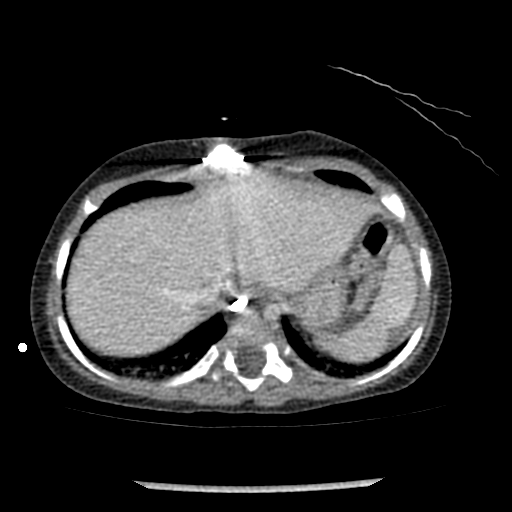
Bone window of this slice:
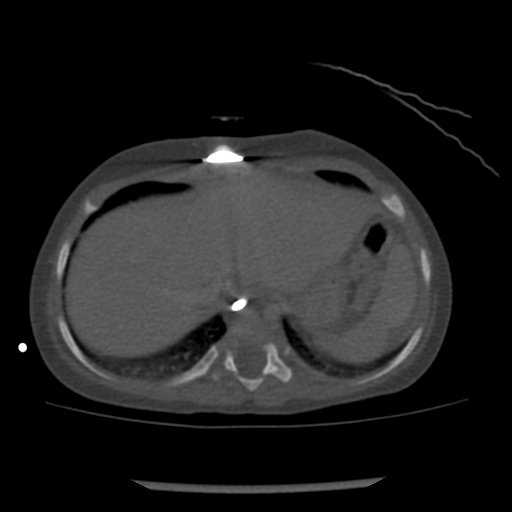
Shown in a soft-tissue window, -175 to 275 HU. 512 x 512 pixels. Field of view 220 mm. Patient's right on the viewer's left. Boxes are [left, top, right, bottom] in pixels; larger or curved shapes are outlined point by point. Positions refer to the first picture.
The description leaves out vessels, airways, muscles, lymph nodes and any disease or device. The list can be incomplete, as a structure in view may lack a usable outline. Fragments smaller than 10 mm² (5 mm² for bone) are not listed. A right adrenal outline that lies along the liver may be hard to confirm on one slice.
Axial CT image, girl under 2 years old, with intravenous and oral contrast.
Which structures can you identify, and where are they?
Liver: outline 268,174 303,178 365,196 377,202 381,209 367,220 343,256 296,289 278,288 234,274 209,276 204,283 209,310 159,349 138,355 114,356 93,348 81,337 68,310 67,280 80,245 100,220 127,206 192,194 235,178; about 61.5 cm² on this slice
Right lung: outline 140,182 162,182 165,184 186,185 188,187 182,191 174,193 153,194 118,205 97,216 87,225 87,222 102,207 109,197 127,186; outline 215,316 219,316 221,318 225,325 225,331 201,355 191,357 189,351 171,351 173,347 178,345 192,331; about 4.2 cm² on this slice
Esophagus: [223, 291, 256, 316]; about 1.2 cm² on this slice
Spinal canal: [234, 343, 267, 377]
Left lung: outline 284,319 288,321 300,335 305,344 313,352 316,359 315,363 311,363 305,360 289,343 284,331; outline 321,170 334,170 339,172 345,172 361,181 366,188 364,190 354,187 345,187 337,183 331,183 319,176 318,172; about 2.1 cm² on this slice
Stomach: outline 336,262 339,262 343,267 345,284 343,315 340,321 331,327 310,331 300,323 293,313 289,304 289,293 307,286; about 4.9 cm² on this slice
Spleen: outline 401,243 407,246 413,259 418,277 418,294 409,318 389,334 384,351 368,360 350,361 320,348 314,341 317,334 353,328 370,312 384,280 388,253; about 9.2 cm² on this slice
Large intestine: outline 377,216 388,220 394,226 396,234 387,251 381,282 373,301 361,315 357,316 350,312 348,305 350,263 364,229; about 5.3 cm² on this slice
Skeleton: [56, 240, 69, 278]; outline 59,317 61,317 65,323 74,343 86,361 95,369 110,378 104,377 90,369 72,352 60,331 58,323; [84, 200, 96, 213]; outline 213,346 216,347 218,354 203,375 176,385 168,384 176,378 180,377 184,373 191,370 208,353; outline 228,351 233,356 233,362 237,369 236,373 238,376 247,379 256,379 260,377 263,378 263,380 255,389 250,390 239,380 232,371 226,369 224,361; outline 269,343 272,343 276,347 278,357 291,370 291,377 286,382 282,381 271,373 265,375 262,373 262,370 267,361 264,346; outline 420,327 422,329 416,344 401,362 378,377 370,379 363,383 358,383 360,380 368,378 385,369 403,350 414,332; [382, 194, 405, 219]; [420, 248, 430, 284]
Outer skin contour: outline 298,131 333,136 375,158 406,186 430,219 447,261 451,299 443,338 427,368 411,383 395,391 287,415 147,411 96,401 64,384 34,344 30,292 36,262 48,232 77,187 110,158 143,144 214,136 252,138